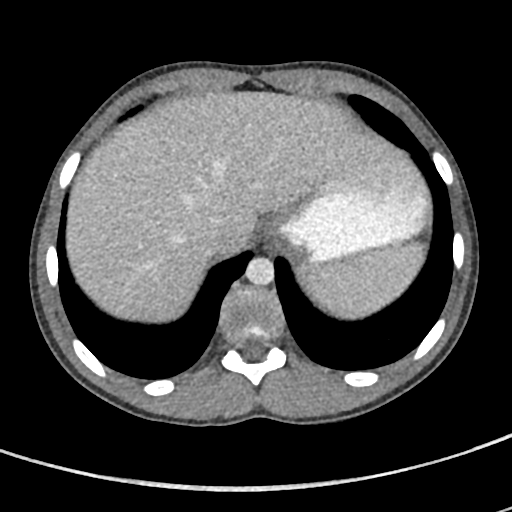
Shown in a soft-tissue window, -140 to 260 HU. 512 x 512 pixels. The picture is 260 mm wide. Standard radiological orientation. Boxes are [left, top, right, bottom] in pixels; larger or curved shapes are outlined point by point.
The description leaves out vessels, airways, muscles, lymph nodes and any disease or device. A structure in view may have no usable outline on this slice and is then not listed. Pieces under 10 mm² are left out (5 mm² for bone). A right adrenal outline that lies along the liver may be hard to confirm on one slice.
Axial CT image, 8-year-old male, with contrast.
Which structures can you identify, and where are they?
Spinal canal: outline 249,339 256,339 260,341 263,345 264,354 261,358 256,360 249,360 244,356 244,345 246,341
Right lung: outline 62,231 63,257 69,277 83,299 111,322 149,330 159,330 183,320 194,307 210,273 219,264 241,254 250,255 241,274 229,284 221,298 217,322 201,354 188,367 172,375 138,377 100,360 74,330 64,308 58,278 59,236
Left lung: outline 356,96 374,102 394,116 425,151 442,180 451,221 451,279 437,318 414,347 382,365 339,369 315,361 292,334 276,284 276,260 285,261 295,287 315,313 338,324 365,322 397,304 421,276 430,257 436,216 434,194 424,170 410,151 366,120 351,103 351,97
Esophagus: [256, 214, 275, 237]
Liver: outline 248,92 293,96 343,108 367,130 401,150 401,172 389,181 353,190 309,190 283,208 260,214 255,220 250,242 240,249 213,257 185,307 173,317 165,320 136,319 101,307 78,280 67,246 70,197 90,155 114,131 167,102 191,96
Spleen: outline 405,242 417,242 423,247 421,266 399,294 366,315 341,318 327,313 312,300 297,278 297,272 302,267
Stomach: outline 406,155 422,176 430,197 429,218 419,235 314,262 302,259 282,241 278,217 306,194 347,193 388,184 404,171
Bones: [46, 246, 57, 285]; outline 75,153 79,154 77,166 69,182 64,187 62,187 60,185 60,174 62,168 67,160; outline 75,340 79,341 95,357 103,368 105,374 104,375 98,375 78,357 73,345; [144, 380, 173, 395]; outline 275,347 283,352 285,355 285,361 283,365 280,367 266,372 257,384 254,384 244,374 226,368 222,363 222,360 230,350 233,350 237,353 242,361 247,364 261,363 267,359 267,355; outline 353,372 369,372 375,374 377,376 377,379 372,384 367,386 353,386 345,380 345,376; outline 440,320 443,320 444,322 444,327 441,335 422,356 415,358 414,357 419,346 436,323; [433, 153, 452, 183]; [453, 234, 463, 267]
Skin surface: outline 309,60 357,66 394,85 427,119 455,160 475,219 479,260 471,310 453,348 423,380 388,403 359,417 320,425 293,425 268,419 221,426 175,425 137,417 93,394 78,383 52,353 38,325 30,293 32,232 46,186 60,156 110,95 129,80 158,66 185,61 272,64